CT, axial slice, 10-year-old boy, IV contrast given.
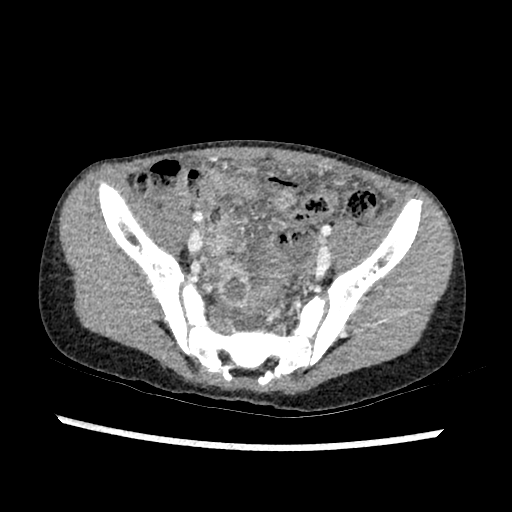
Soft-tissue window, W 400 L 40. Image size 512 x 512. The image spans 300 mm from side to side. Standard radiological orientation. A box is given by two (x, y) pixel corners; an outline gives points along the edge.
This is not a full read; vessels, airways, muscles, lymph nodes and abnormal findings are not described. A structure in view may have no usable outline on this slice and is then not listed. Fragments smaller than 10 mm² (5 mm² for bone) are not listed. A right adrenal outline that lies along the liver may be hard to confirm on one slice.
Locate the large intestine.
Outline (163, 158) (176, 158) (188, 166) (201, 169) (213, 188) (211, 196) (199, 201) (183, 196) (163, 202) (149, 201) (140, 197) (134, 188) (135, 176) (157, 160); (247, 266)-(277, 313); (289, 188)-(338, 223); (342, 189)-(377, 221).
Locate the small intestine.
Outline (210, 168) (234, 176) (252, 176) (260, 182) (267, 175) (275, 175) (299, 182) (302, 189) (298, 193) (297, 200) (280, 213) (272, 206) (267, 195) (255, 200) (249, 200) (237, 194) (221, 195) (208, 176) (207, 170); outline (220, 223) (225, 224) (231, 231) (232, 237) (227, 252) (228, 254) (245, 269) (249, 276) (251, 286) (245, 304) (242, 307) (228, 305) (222, 300) (218, 291) (219, 266) (217, 258) (209, 245) (208, 237) (212, 229); (260, 224)-(316, 282).
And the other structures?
- Skeleton: outline (102, 183) (117, 191) (144, 233) (177, 262) (184, 277) (178, 297) (187, 339) (194, 326) (188, 322) (182, 292) (189, 283) (201, 298) (206, 325) (217, 334) (230, 336) (237, 332) (262, 332) (280, 337) (293, 336) (303, 308) (316, 296) (324, 301) (317, 331) (328, 313) (327, 291) (336, 278) (358, 266) (378, 248) (411, 199) (421, 201) (421, 210) (418, 229) (408, 250) (361, 295) (342, 331) (319, 359) (261, 384) (258, 382) (260, 377) (268, 371) (274, 373) (280, 362) (278, 356) (271, 354) (255, 367) (245, 367) (237, 365) (223, 348) (217, 349) (220, 364) (230, 366) (227, 371) (231, 379) (227, 380) (221, 371) (209, 371) (198, 357) (180, 347) (147, 274) (117, 243) (106, 225) (99, 200) with a hole (316, 330) (317, 335) (312, 351) (307, 339)
- Outer skin contour: outline (216, 140) (272, 140) (323, 148) (403, 176) (429, 190) (453, 223) (465, 274) (463, 327) (447, 361) (427, 377) (397, 391) (337, 409) (295, 412) (170, 393) (95, 371) (61, 353) (42, 322) (38, 279) (48, 227) (67, 186) (83, 169) (100, 160)